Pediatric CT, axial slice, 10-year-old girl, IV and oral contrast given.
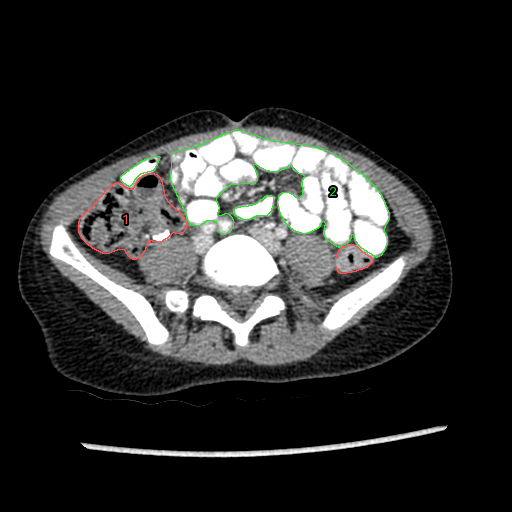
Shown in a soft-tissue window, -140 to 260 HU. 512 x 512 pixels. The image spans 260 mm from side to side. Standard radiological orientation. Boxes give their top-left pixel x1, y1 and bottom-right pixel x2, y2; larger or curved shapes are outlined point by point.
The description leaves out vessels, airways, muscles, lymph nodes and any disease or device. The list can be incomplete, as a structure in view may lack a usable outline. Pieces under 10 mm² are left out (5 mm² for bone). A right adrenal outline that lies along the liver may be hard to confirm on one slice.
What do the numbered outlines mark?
1: large intestine
2: small intestine
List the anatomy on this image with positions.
The small intestine is at outline [151, 156, 160, 157, 157, 165, 153, 170, 141, 173, 130, 186, 126, 185, 121, 181, 120, 176, 122, 174, 140, 161]; outline [235, 129, 270, 140, 322, 148, 362, 173, 379, 191, 389, 212, 384, 228, 387, 244, 382, 254, 376, 257, 361, 248, 353, 234, 347, 243, 339, 247, 334, 245, 323, 234, 323, 221, 308, 233, 290, 228, 280, 215, 278, 196, 289, 192, 298, 198, 302, 194, 304, 176, 290, 165, 269, 171, 254, 164, 255, 183, 231, 184, 216, 198, 217, 214, 228, 213, 233, 219, 229, 232, 221, 234, 213, 220, 201, 225, 190, 224, 170, 181, 171, 154]; outline [266, 195, 271, 195, 274, 199, 271, 211, 267, 215, 257, 215, 250, 219, 242, 219, 234, 214, 234, 208, 254, 204]. Large intestine at outline [147, 173, 160, 177, 165, 197, 185, 219, 185, 230, 182, 233, 173, 232, 162, 241, 149, 241, 136, 259, 130, 258, 123, 249, 102, 253, 88, 245, 78, 232, 79, 218, 112, 184, 118, 182, 131, 189, 138, 178]; x1=335 y1=244 x2=372 y2=273. The bones are at outline [57, 226, 63, 227, 83, 257, 102, 275, 114, 283, 138, 293, 145, 299, 158, 321, 167, 331, 167, 337, 162, 343, 151, 343, 136, 317, 107, 289, 71, 264, 54, 257, 50, 253, 53, 232]; x1=166 y1=290 x2=187 y2=311; outline [270, 295, 278, 297, 283, 302, 283, 308, 275, 315, 258, 321, 249, 331, 245, 345, 239, 345, 236, 342, 234, 332, 226, 325, 215, 320, 202, 319, 194, 314, 194, 306, 196, 301, 202, 296, 210, 296, 232, 319, 238, 323, 243, 323, 255, 313, 264, 299]; outline [236, 234, 253, 238, 271, 256, 277, 272, 266, 282, 260, 285, 226, 285, 219, 283, 206, 272, 204, 258, 208, 250, 221, 240]; outline [398, 259, 401, 259, 403, 265, 397, 279, 392, 284, 363, 305, 342, 325, 333, 329, 324, 325, 326, 317, 336, 302, 381, 273]. Skin surface: outline [264, 108, 294, 110, 333, 126, 399, 168, 422, 188, 441, 221, 451, 261, 451, 294, 438, 324, 418, 343, 393, 359, 364, 371, 336, 377, 283, 383, 224, 382, 165, 395, 133, 396, 101, 391, 64, 376, 48, 356, 40, 329, 22, 297, 18, 282, 22, 242, 40, 204, 53, 189, 75, 173, 179, 116, 209, 110, 237, 117].